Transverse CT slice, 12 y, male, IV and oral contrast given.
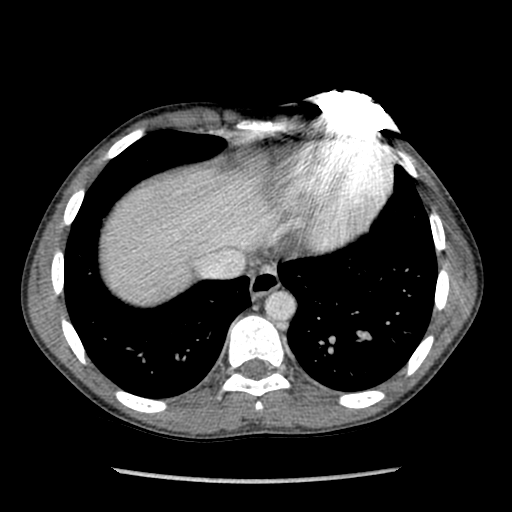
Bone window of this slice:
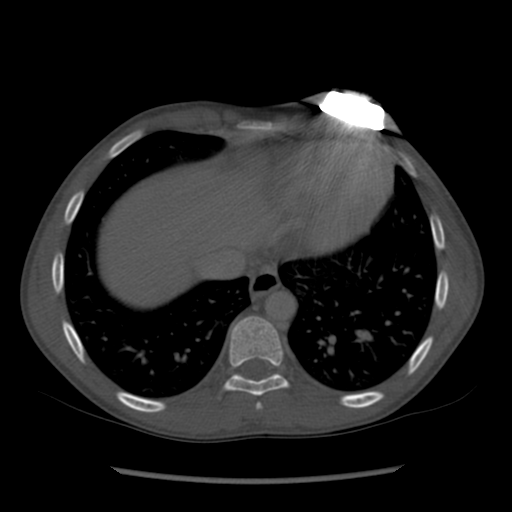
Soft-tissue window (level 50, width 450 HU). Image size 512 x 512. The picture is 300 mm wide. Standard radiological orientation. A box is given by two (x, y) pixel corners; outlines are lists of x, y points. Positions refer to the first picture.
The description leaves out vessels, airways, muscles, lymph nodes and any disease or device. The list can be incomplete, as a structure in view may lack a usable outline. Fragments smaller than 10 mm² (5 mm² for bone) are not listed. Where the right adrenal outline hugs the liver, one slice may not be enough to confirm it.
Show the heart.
Outline (322, 136) (359, 140) (382, 150) (392, 161) (392, 183) (386, 199) (362, 233) (335, 248) (315, 252) (305, 245) (276, 204) (269, 188) (269, 172) (274, 156) (282, 148); 36.9 cm².
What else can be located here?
- Right lung: outline (160, 130) (216, 136) (223, 141) (223, 146) (203, 159) (181, 161) (147, 175) (110, 205) (97, 226) (95, 265) (99, 281) (108, 294) (124, 306) (146, 311) (168, 304) (202, 282) (245, 277) (248, 280) (249, 304) (230, 321) (219, 353) (193, 386) (173, 395) (146, 397) (121, 387) (88, 354) (68, 310) (64, 266) (72, 224) (94, 182) (115, 157) (135, 142) with a hole (126, 345) (138, 351) (143, 349) (148, 361) (142, 364) (134, 352) (122, 348) with a hole (187, 347) (190, 350) (186, 361) (176, 362) (173, 353) (181, 354); 69.8 cm²
- Liver: outline (197, 167) (256, 170) (277, 216) (278, 231) (256, 251) (223, 253) (204, 261) (197, 268) (195, 280) (190, 285) (163, 301) (138, 306) (121, 299) (105, 283) (100, 270) (100, 241) (110, 215) (136, 188) (168, 174); 58.1 cm²
- Spinal canal: (242, 359)-(269, 379)
- Esophagus: (249, 268)-(280, 298); 2.5 cm²
- Left lung: outline (397, 167) (411, 179) (429, 222) (436, 268) (429, 320) (406, 361) (387, 378) (363, 389) (336, 389) (313, 377) (301, 365) (288, 342) (288, 330) (298, 311) (298, 300) (281, 281) (278, 268) (285, 262) (330, 256) (369, 234) (394, 195) with a hole (356, 329) (367, 329) (374, 339) (362, 344) (355, 342) with a hole (330, 334) (336, 337) (334, 354) (324, 356) (325, 349) (320, 348) (317, 341); 69.0 cm²
- Bones: (52, 253)-(63, 292); outline (63, 322) (67, 322) (73, 328) (79, 338) (83, 348) (83, 361) (81, 361) (76, 356) (69, 345) (62, 329); outline (79, 191) (83, 194) (81, 203) (75, 216) (70, 222) (67, 223) (64, 220) (66, 206) (71, 197); outline (138, 130) (141, 133) (138, 138) (116, 155) (111, 157) (108, 154) (110, 149) (116, 142); outline (119, 392) (125, 392) (141, 398) (154, 400) (162, 403) (164, 407) (160, 411) (155, 412) (138, 411) (123, 404) (117, 396); (224, 374)-(288, 395); (230, 313)-(282, 366); (240, 122)-(283, 136); (341, 391)-(382, 408); (381, 146)-(389, 153); (403, 156)-(415, 175); outline (429, 337) (432, 339) (429, 351) (418, 367) (412, 373) (409, 373) (408, 365) (412, 355) (419, 345); (430, 216)-(445, 248); (435, 272)-(449, 308)
- Skin surface: outline (333, 90) (359, 92) (382, 108) (397, 133) (436, 174) (473, 235) (481, 259) (483, 289) (477, 313) (452, 353) (414, 396) (389, 415) (363, 425) (311, 437) (260, 435) (224, 441) (184, 441) (147, 433) (98, 407) (41, 351) (22, 313) (20, 290) (26, 257) (40, 221) (64, 180) (106, 136) (147, 110) (184, 102) (215, 102) (246, 108) (307, 105) (319, 95)